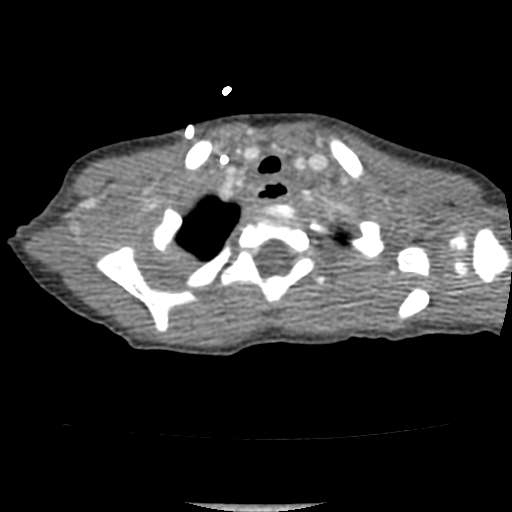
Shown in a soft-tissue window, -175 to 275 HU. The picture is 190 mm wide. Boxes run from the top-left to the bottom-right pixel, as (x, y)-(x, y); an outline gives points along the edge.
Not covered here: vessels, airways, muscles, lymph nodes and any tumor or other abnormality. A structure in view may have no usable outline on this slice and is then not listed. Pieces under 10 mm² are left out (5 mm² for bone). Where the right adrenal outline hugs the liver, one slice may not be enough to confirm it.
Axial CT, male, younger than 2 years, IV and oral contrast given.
Structures:
| Organ or tissue | Where |
|---|---|
| Right lung | (177, 197)-(238, 259) |
| Esophagus | (250, 175)-(296, 206) |
| Spinal canal | (256, 239)-(292, 275) |
| Bones | outline (123, 247) (128, 247) (132, 251) (132, 259) (136, 268) (145, 284) (152, 291) (165, 294) (189, 292) (192, 296) (191, 299) (173, 304) (168, 309) (167, 327) (164, 330) (161, 331) (156, 327) (152, 313) (142, 300) (110, 278) (98, 267) (98, 262) (101, 259); (153, 209)-(181, 250); (185, 142)-(210, 169); (189, 248)-(230, 285); outline (246, 250) (251, 256) (257, 273) (266, 282) (272, 277) (283, 277) (288, 275) (294, 265) (302, 258) (309, 258) (312, 261) (312, 266) (306, 274) (291, 284) (277, 300) (269, 301) (262, 288) (251, 281) (233, 281) (228, 284) (224, 284) (222, 282) (223, 273) (234, 263) (239, 254); (239, 221)-(308, 251); (275, 205)-(292, 216); (332, 141)-(361, 176); (354, 221)-(383, 257); (397, 247)-(429, 275); (399, 289)-(429, 317); (451, 235)-(465, 249); (473, 229)-(509, 282) |
| Skin surface | outline (270, 112) (306, 112) (335, 117) (402, 145) (469, 166) (491, 181) (510, 204) (510, 209) (506, 208) (511, 230) (511, 282) (507, 300) (510, 309) (504, 317) (491, 329) (469, 334) (353, 339) (323, 344) (272, 343) (218, 355) (152, 350) (133, 345) (70, 310) (41, 287) (17, 257) (13, 245) (17, 232) (48, 202) (69, 169) (87, 153) (112, 143) (170, 131) (207, 119) |